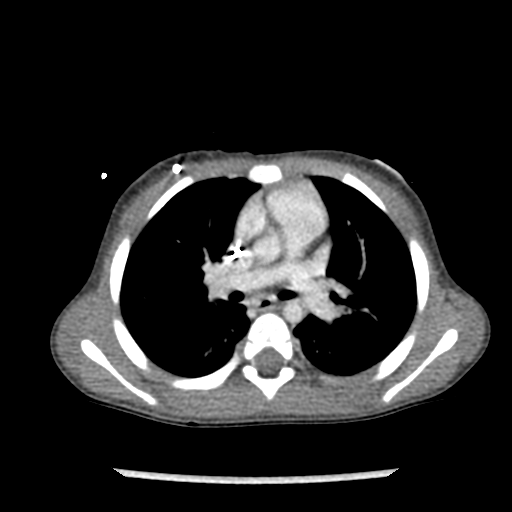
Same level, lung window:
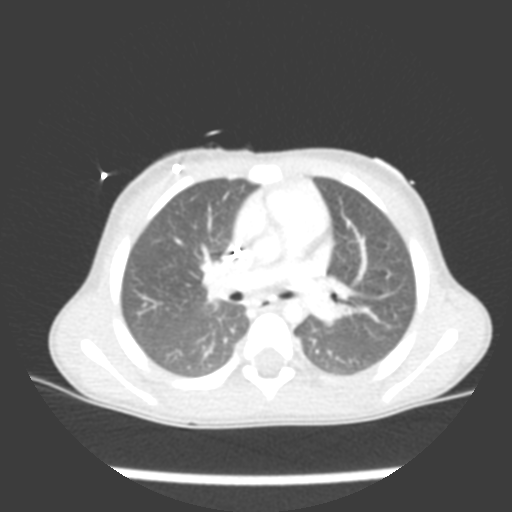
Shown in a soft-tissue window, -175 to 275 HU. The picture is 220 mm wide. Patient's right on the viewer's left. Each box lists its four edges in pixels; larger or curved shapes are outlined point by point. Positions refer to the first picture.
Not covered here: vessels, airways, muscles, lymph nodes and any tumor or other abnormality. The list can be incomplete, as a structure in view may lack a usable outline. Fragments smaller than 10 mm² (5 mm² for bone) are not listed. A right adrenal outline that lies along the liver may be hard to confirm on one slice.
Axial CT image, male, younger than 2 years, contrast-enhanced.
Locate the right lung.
Outline (215, 178) (242, 178) (255, 185) (237, 212) (231, 238) (221, 256) (212, 260) (206, 255) (200, 266) (206, 303) (216, 307) (231, 294) (240, 293) (239, 303) (244, 308) (248, 326) (223, 364) (207, 373) (187, 376) (160, 366) (138, 344) (122, 313) (122, 280) (134, 243) (157, 213) (181, 191).
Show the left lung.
Outline (317, 177) (331, 178) (356, 190) (387, 217) (405, 244) (415, 280) (413, 315) (399, 341) (381, 359) (348, 374) (327, 371) (312, 362) (294, 332) (309, 316) (331, 325) (352, 312) (347, 301) (353, 291) (328, 272) (334, 240) (328, 208) (314, 182).
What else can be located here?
- Spinal canal: left=258, top=348, right=279, bottom=372
- Heart: outline (281, 181) (302, 181) (313, 186) (327, 214) (329, 256) (323, 277) (314, 289) (262, 281) (247, 269) (236, 252) (235, 229) (245, 204) (263, 188)
- Esophagus: left=253, top=293, right=276, bottom=311
- Skeleton: outline (84, 339) (87, 339) (93, 343) (101, 351) (113, 368) (127, 382) (135, 388) (150, 395) (155, 400) (155, 403) (151, 404) (134, 393) (107, 369) (87, 356) (81, 348) (81, 342); outline (125, 238) (127, 238) (129, 241) (129, 248) (121, 275) (117, 301) (114, 302) (110, 291) (110, 268) (114, 255) (119, 245); outline (114, 320) (118, 320) (124, 326) (142, 352) (146, 359) (145, 369) (136, 365) (125, 353) (116, 336) (114, 329); outline (185, 177) (190, 177) (192, 181) (177, 191) (156, 212) (150, 217) (148, 217) (148, 214) (154, 204) (173, 185); outline (235, 357) (237, 358) (237, 362) (234, 367) (225, 379) (216, 387) (209, 389) (184, 389) (176, 387) (173, 384) (176, 380) (200, 378) (212, 374) (224, 367); outline (245, 366) (252, 366) (255, 368) (257, 375) (263, 379) (277, 378) (280, 374) (280, 371) (284, 367) (290, 368) (293, 371) (293, 376) (283, 383) (276, 390) (273, 396) (269, 399) (254, 383) (244, 375) (243, 369); left=244, top=313, right=292, bottom=359; left=250, top=165, right=281, bottom=183; outline (347, 173) (349, 173) (364, 183) (381, 200) (385, 209) (377, 205) (360, 190) (344, 182) (342, 179) (344, 175); outline (412, 334) (414, 336) (414, 340) (412, 346) (404, 359) (393, 371) (377, 379) (376, 376) (379, 372) (379, 367) (381, 363) (400, 343); outline (449, 329) (454, 329) (457, 332) (457, 339) (452, 346) (436, 356) (409, 383) (400, 389) (388, 401) (385, 401) (383, 397) (387, 391) (396, 384) (403, 381) (415, 371) (429, 356) (442, 336); outline (412, 240) (414, 240) (418, 244) (424, 253) (429, 272) (427, 298) (421, 310) (419, 308) (416, 273) (410, 250) (410, 242)
- Outer skin contour: outline (198, 150) (250, 153) (333, 150) (371, 158) (395, 170) (420, 200) (450, 274) (485, 313) (489, 333) (477, 361) (452, 386) (424, 403) (380, 417) (341, 423) (237, 427) (177, 425) (113, 409) (84, 395) (68, 380) (54, 358) (51, 346) (54, 325) (87, 278) (108, 220) (124, 191) (158, 162)